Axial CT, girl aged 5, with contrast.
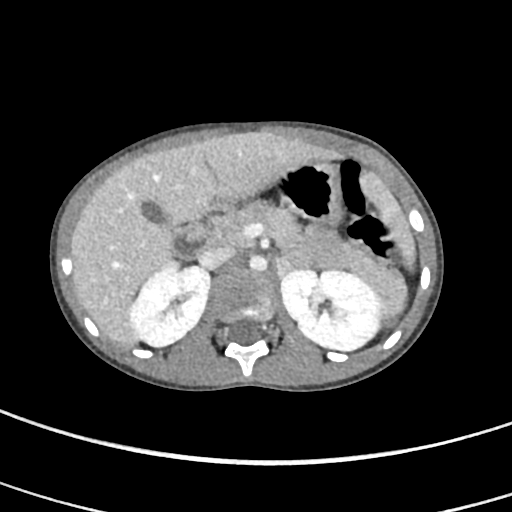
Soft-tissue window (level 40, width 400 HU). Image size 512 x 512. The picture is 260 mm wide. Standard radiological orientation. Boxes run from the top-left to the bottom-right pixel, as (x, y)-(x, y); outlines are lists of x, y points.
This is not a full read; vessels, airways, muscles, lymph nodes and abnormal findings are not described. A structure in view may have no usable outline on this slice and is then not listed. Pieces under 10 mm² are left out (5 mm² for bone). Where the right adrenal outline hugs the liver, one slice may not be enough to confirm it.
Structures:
Liver: outline (241, 134) (288, 136) (345, 157) (302, 163) (247, 197) (214, 197) (196, 219) (184, 223) (170, 223) (160, 202) (150, 197) (142, 199) (138, 205) (139, 215) (154, 226) (167, 226) (171, 230) (171, 256) (143, 279) (131, 298) (126, 321) (137, 341) (111, 339) (85, 311) (74, 288) (70, 249) (86, 201) (112, 174) (135, 160); 52.6 cm²
Right kidney: outline (172, 262) (177, 262) (183, 268) (197, 266) (203, 269) (209, 276) (209, 292) (196, 324) (178, 340) (155, 347) (135, 334) (129, 324) (129, 313) (148, 277); 12.8 cm²
Gallbladder: (140, 199)-(167, 224); 1.3 cm²
Duodenum: outline (215, 199) (235, 200) (237, 208) (229, 212) (222, 219) (217, 234) (207, 249) (194, 258) (184, 258) (177, 255) (171, 248) (175, 230) (180, 226) (197, 221) (204, 214) (210, 203); 5.0 cm²
Pancreas: outline (255, 202) (285, 210) (294, 217) (300, 229) (299, 239) (294, 247) (288, 250) (281, 249) (277, 241) (266, 234) (266, 226) (262, 221) (249, 221) (241, 226) (242, 233) (253, 242) (253, 245) (245, 248) (236, 248) (232, 244) (214, 245) (226, 217); outline (344, 244) (352, 246) (376, 263) (386, 273) (392, 289) (391, 296) (387, 300) (381, 300) (375, 289) (364, 278) (353, 271) (344, 252); 9.4 cm²
Spinal canal: (231, 320)-(262, 344)
Stomach: outline (309, 164) (325, 164) (334, 169) (339, 185) (341, 221) (337, 223) (314, 221) (296, 212) (258, 200) (250, 201) (242, 207) (238, 206) (240, 200) (253, 197) (291, 170); 9.2 cm²
Left kidney: outline (297, 270) (312, 270) (318, 278) (324, 270) (340, 271) (364, 281) (379, 300) (380, 322) (375, 333) (359, 347) (347, 351) (324, 347) (304, 335) (286, 310) (281, 293) (284, 277); 16.2 cm²
Small intestine: (285, 223)-(348, 269); 5.2 cm²
Large intestine: outline (345, 159) (354, 159) (362, 167) (359, 176) (360, 189) (367, 201) (377, 208) (393, 236) (401, 266) (399, 275) (390, 277) (378, 262) (356, 247) (346, 236) (342, 189) (337, 167) (338, 163); 9.0 cm²
Spleen: outline (368, 173) (374, 173) (386, 186) (405, 220) (415, 250) (414, 265) (412, 269) (404, 263) (392, 229) (381, 209) (366, 196) (362, 188) (361, 178); (382, 277)-(406, 315); 6.1 cm²
Bones: (62, 259)-(71, 274); (85, 318)-(98, 335); (133, 349)-(151, 358); outline (260, 340) (264, 341) (268, 351) (264, 355) (257, 357) (252, 365) (250, 374) (244, 375) (239, 362) (234, 357) (227, 356) (225, 354) (225, 351) (229, 344) (232, 342) (240, 346) (246, 347); (328, 352)-(347, 361); (383, 331)-(400, 348); (409, 210)-(423, 231); (421, 267)-(430, 288)
Skin surface: outline (257, 120) (293, 120) (341, 128) (377, 143) (404, 168) (429, 204) (441, 237) (443, 275) (439, 297) (429, 321) (413, 344) (387, 367) (360, 381) (320, 391) (264, 387) (176, 390) (146, 383) (120, 371) (82, 342) (56, 299) (50, 273) (50, 238) (62, 202) (91, 169) (142, 138) (187, 124)